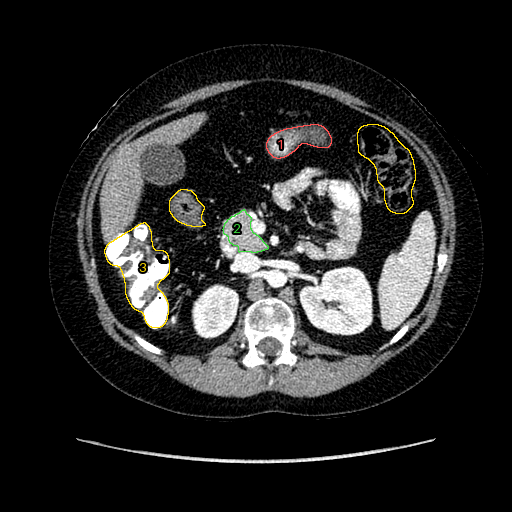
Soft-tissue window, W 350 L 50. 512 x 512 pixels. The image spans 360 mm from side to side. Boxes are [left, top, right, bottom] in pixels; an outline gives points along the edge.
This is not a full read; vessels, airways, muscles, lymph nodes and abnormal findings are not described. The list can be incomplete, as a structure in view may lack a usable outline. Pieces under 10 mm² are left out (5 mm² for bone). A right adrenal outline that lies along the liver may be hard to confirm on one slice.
CT, axial slice, boy aged 13, with intravenous and oral contrast.
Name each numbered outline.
1: stomach
2: pancreas
3: large intestine
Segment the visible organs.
- Liver: outline 201,111 207,114 206,119 181,141 151,141 139,148 138,162 143,188 137,209 132,221 124,230 108,241 105,240 102,233 100,194 116,152 127,143 165,124
- Large intestine: outline 143,222 149,226 153,247 165,251 169,259 169,273 157,285 168,303 167,319 160,327 149,326 143,314 131,306 125,294 125,283 120,268 110,264 104,253 109,242; outline 180,189 191,190 196,195 197,199 204,206 201,219 205,223 205,225 186,225 177,221 172,216 169,211 169,200; outline 367,124 378,124 387,128 411,154 415,169 415,180 411,190 413,204 404,213 395,213 387,208 384,200 384,189 377,180 374,165 358,152 357,132 361,126
- Gallbladder: outline 153,143 174,144 180,150 185,162 185,174 180,180 171,184 156,184 144,177 140,162 140,151 144,146
- Right kidney: outline 214,284 226,286 234,290 238,296 238,306 235,318 230,326 222,333 207,338 196,333 192,312 196,300 205,290
- Duodenum: outline 223,235 226,237 227,244 236,247 235,253 230,258 223,252 220,247 219,241
- Pancreas: outline 243,209 251,217 250,227 252,231 258,235 268,246 267,249 257,252 239,252 238,247 230,243 228,237 223,233 222,229 227,219
- Spinal canal: outline 268,336 275,337 280,342 279,349 272,355 265,354 258,346 259,341 262,338
- Stomach: outline 310,124 321,125 328,131 331,137 331,143 328,147 317,147 302,143 294,151 280,158 273,157 268,152 266,148 266,142 271,135 286,128
- Small intestine: outline 305,164 327,168 327,174 331,178 345,178 355,184 363,194 363,242 359,247 359,253 354,257 345,260 311,257 304,247 298,246 295,242 301,237 326,247 330,241 337,238 332,223 332,210 335,204 329,194 321,196 313,187 308,187 291,200 289,207 278,204 269,195 268,191 273,183 295,176
- Left kidney: outline 342,266 353,266 362,271 371,290 372,321 367,327 353,334 331,333 313,325 299,297 299,291 304,286 318,285 326,271
- Spleen: outline 425,209 430,212 435,228 431,275 422,296 411,312 395,328 386,330 382,327 379,311 380,273 387,257 404,243 416,216
- Bones: [136, 337, 159, 353]; outline 267,298 275,298 283,301 292,314 293,334 289,339 289,351 295,356 295,361 291,365 288,363 276,363 281,355 283,344 271,335 264,336 254,346 258,352 258,356 263,360 262,363 250,367 243,361 249,352 249,341 244,332 246,314 256,300; [391, 326, 407, 342]; [438, 254, 446, 270]
- Skin surface: outline 238,44 292,44 318,48 351,58 390,77 422,104 456,151 473,185 483,234 483,271 471,316 453,347 426,377 401,395 375,407 338,417 264,413 227,421 198,419 166,411 123,393 100,376 74,346 56,311 48,274 50,229 60,188 84,141 110,108 150,75 188,56